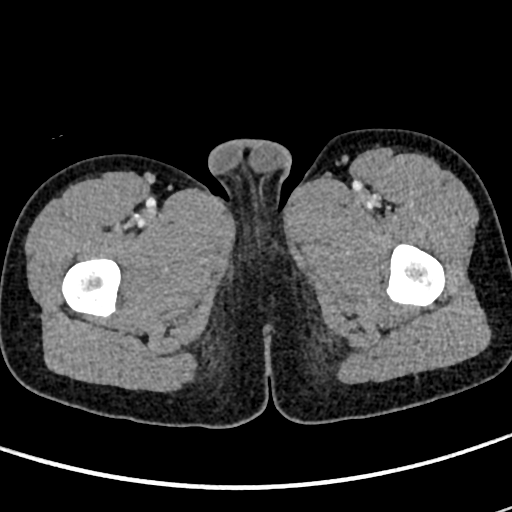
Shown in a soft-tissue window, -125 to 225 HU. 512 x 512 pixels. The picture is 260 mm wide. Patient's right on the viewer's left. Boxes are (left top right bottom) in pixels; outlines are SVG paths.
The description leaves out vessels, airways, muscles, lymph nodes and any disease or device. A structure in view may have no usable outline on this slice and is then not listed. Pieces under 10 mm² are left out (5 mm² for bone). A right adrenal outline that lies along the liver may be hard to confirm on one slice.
Axial CT image, 8 y, boy, with contrast.
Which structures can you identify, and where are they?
- Gonads (testes): outline M230 141H238L241 143L243 149L241 157L238 163L229 171L221 174H215L209 166L210 153L218 146Z; outline M259 141L274 143L284 151L285 160L278 169L269 172H258L250 166L248 156L253 146Z
- Bones: outline M92 259H109L116 264L120 272V281L114 304L115 309L106 316L73 309L62 292V284L67 272L77 263Z; outline M401 244L411 245L425 252L442 267L444 286L438 296L426 305L400 303L394 301L387 292L391 257L394 249Z
- Skin surface: outline M365 128L406 129L436 138L461 155L483 182L510 246L509 369L463 393L380 417L310 425L267 411L234 427L204 429L143 425L68 407L32 393L1 363V254L25 203L41 184L58 171L95 156L133 154L203 177L213 150L238 138H260L280 144L289 153L295 169L300 171L334 137Z